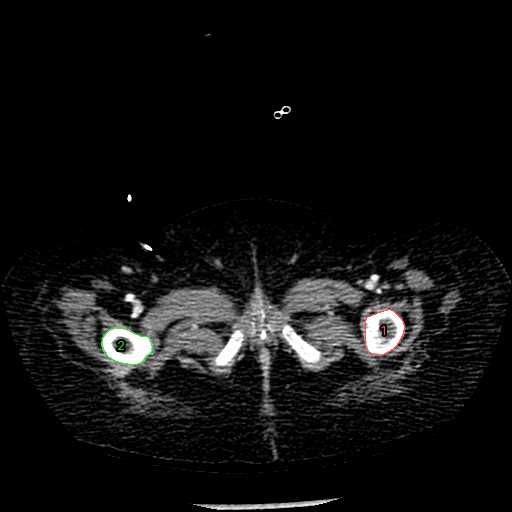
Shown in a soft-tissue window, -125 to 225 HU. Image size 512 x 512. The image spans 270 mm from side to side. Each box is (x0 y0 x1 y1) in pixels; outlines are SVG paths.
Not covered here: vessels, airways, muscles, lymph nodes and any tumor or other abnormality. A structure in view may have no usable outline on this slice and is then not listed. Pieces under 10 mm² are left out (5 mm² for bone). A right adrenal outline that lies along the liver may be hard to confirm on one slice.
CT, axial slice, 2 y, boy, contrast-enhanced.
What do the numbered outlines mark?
1: left proximal femur
2: right proximal femur
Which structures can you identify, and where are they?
- Right proximal femur: (101 327 153 364)
- Left proximal femur: (365 309 404 355)
- Other bones: outline M236 331H239L242 334L240 345L226 363L222 365L218 364L216 362L217 357Z; outline M286 326L290 328L291 332H293L319 353V356L316 360L308 361L298 353L283 333V330Z
- Skin surface: outline M242 198L278 199L326 212L348 227L353 245L371 226L402 218L450 222L469 230L486 243L510 273V299L489 359L462 406L450 418L425 431L383 445L321 459L262 465L155 459L93 445L73 434L46 402L22 359L1 298L2 278L33 245L72 230L121 232L150 246L157 254L160 233L177 218L211 204Z